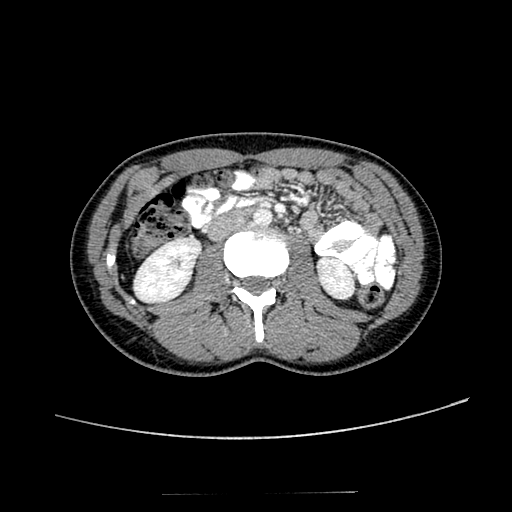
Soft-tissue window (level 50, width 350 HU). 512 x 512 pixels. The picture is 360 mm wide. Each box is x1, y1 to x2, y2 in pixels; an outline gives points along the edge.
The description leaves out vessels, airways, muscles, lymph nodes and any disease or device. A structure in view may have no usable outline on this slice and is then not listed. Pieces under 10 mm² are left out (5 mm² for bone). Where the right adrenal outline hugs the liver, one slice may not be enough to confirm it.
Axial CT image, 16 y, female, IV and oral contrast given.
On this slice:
[{"structure": "spinal canal", "location": ["x1=243 y1=276 x2=269 y2=295"]},
{"structure": "small intestine", "location": ["outline [260, 165, 312, 173, 329, 170, 356, 191, 381, 217, 384, 230, 392, 238, 396, 253, 392, 287, 386, 290, 378, 280, 360, 283, 345, 260, 337, 255, 315, 252, 300, 225, 301, 214, 311, 207, 318, 212, 323, 225, 331, 228, 350, 212, 344, 199, 332, 187, 318, 180, 311, 183, 283, 180, 268, 191, 251, 191, 251, 194, 269, 194, 273, 205, 233, 207, 202, 226, 194, 227, 192, 216, 183, 203, 189, 189, 203, 184, 220, 186, 235, 167, 246, 170, 251, 178, 260, 178, 263, 173]"]},
{"structure": "large intestine", "location": ["outline [215, 168, 228, 170, 228, 176, 217, 184, 208, 181, 195, 183, 185, 190, 181, 199, 181, 206, 191, 220, 189, 231, 158, 246, 140, 259, 133, 257, 128, 247, 128, 234, 142, 205, 171, 182, 195, 172]", "x1=248 y1=167 x2=260 y2=176", "x1=358 y1=282 x2=383 y2=308"]},
{"structure": "right kidney", "location": ["outline [183, 237, 194, 238, 201, 244, 201, 250, 195, 260, 186, 287, 180, 294, 171, 299, 154, 303, 141, 301, 132, 290, 132, 281, 137, 269, 154, 250, 167, 242]"]},
{"structure": "left kidney", "location": ["x1=317 y1=257 x2=354 y2=300"]},
{"structure": "bones", "location": ["x1=107 y1=254 x2=115 y2=265", "x1=224 y1=231 x2=289 y2=277", "outline [235, 287, 240, 287, 252, 295, 256, 296, 259, 296, 264, 291, 267, 291, 272, 288, 275, 290, 275, 301, 271, 304, 265, 305, 262, 308, 261, 315, 264, 336, 260, 342, 257, 341, 255, 338, 254, 312, 246, 303, 243, 302, 236, 295, 233, 291]"]},
{"structure": "skin surface", "location": ["outline [224, 132, 298, 134, 355, 146, 391, 164, 419, 193, 439, 233, 441, 275, 424, 317, 396, 349, 367, 365, 332, 375, 297, 373, 270, 363, 256, 362, 217, 375, 191, 377, 165, 373, 137, 363, 114, 347, 96, 328, 78, 298, 70, 269, 72, 234, 85, 205, 105, 178, 130, 156, 166, 142]"]}]